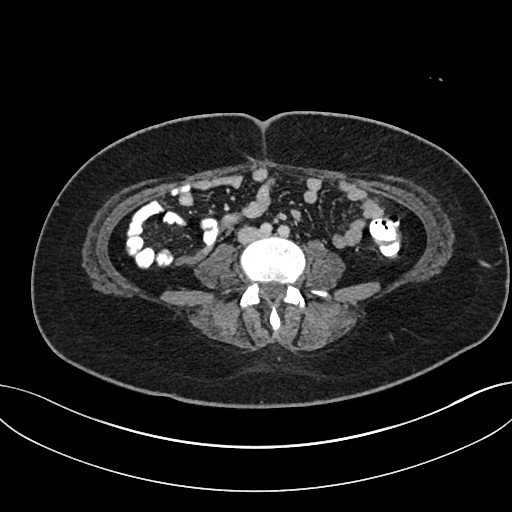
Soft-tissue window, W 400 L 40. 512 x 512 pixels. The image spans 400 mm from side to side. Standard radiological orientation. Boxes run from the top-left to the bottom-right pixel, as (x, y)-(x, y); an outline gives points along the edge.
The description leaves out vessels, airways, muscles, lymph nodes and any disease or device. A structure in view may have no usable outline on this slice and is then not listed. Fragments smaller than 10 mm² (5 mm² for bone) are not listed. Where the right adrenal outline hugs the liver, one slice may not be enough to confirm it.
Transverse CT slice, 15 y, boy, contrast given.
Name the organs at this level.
Small intestine and large intestine.
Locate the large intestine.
Outline (392, 213) (398, 213) (400, 215) (400, 221) (398, 226) (401, 233) (401, 245) (399, 252) (395, 257) (387, 258) (381, 253) (371, 236) (369, 232) (369, 224) (374, 219) (382, 218).
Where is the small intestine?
Outline (270, 178) (274, 178) (276, 181) (269, 190) (270, 203) (266, 210) (257, 217) (246, 218) (229, 226) (215, 240) (210, 252) (197, 263) (177, 266) (170, 264) (160, 267) (153, 261) (148, 267) (142, 268) (137, 265) (134, 257) (127, 253) (127, 230) (133, 214) (142, 206) (157, 200) (166, 210) (177, 214) (186, 223) (186, 225) (178, 225) (174, 221) (172, 224) (163, 221) (165, 210) (152, 214) (142, 223) (142, 232) (139, 235) (143, 240) (142, 249) (149, 247) (157, 253) (165, 248) (176, 258) (194, 255) (206, 244) (202, 237) (204, 230) (199, 222) (211, 218) (219, 221) (227, 214) (240, 212) (256, 199) (259, 187); outline (237, 175) (242, 176) (238, 187) (234, 187) (230, 184) (220, 184) (209, 189) (198, 189) (190, 187) (189, 189) (192, 195) (193, 204) (189, 206) (179, 203) (178, 193) (175, 195) (172, 195) (170, 193) (170, 191) (173, 188) (189, 182) (197, 180) (212, 180); outline (258, 168) (264, 168) (267, 174) (266, 177) (260, 181) (255, 180) (252, 175) (252, 172); (291, 210)-(300, 221); outline (309, 177) (320, 180) (321, 184) (320, 188) (315, 191) (317, 197) (316, 200) (312, 203) (307, 202) (303, 196) (303, 194) (307, 190) (307, 178); outline (338, 180) (352, 183) (366, 193) (384, 212) (383, 216) (369, 218) (365, 221) (366, 225) (362, 229) (361, 239) (359, 242) (353, 246) (346, 245) (342, 248) (336, 248) (334, 246) (332, 242) (333, 234) (337, 233) (341, 236) (344, 236) (346, 231) (350, 229) (351, 224) (363, 216) (364, 210) (361, 207) (360, 200) (351, 200) (348, 198) (348, 193) (338, 186).
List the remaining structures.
- Skeleton: outline (265, 238) (281, 238) (293, 243) (300, 249) (303, 254) (304, 265) (301, 273) (293, 282) (282, 282) (279, 279) (253, 280) (246, 273) (241, 261) (244, 251) (252, 243); outline (253, 284) (256, 284) (258, 287) (258, 302) (248, 304) (245, 306) (241, 305) (241, 299) (243, 294); (270, 308)-(279, 329); outline (289, 286) (296, 288) (298, 290) (303, 298) (304, 302) (302, 306) (298, 302) (295, 304) (284, 300); (313, 290)-(325, 295)
- Outer skin contour: outline (294, 111) (348, 114) (396, 126) (440, 147) (470, 173) (495, 213) (510, 255) (510, 294) (494, 329) (472, 349) (414, 379) (362, 397) (310, 407) (230, 409) (193, 405) (114, 385) (63, 361) (38, 328) (30, 283) (34, 253) (46, 217) (76, 171) (113, 142) (169, 120) (223, 112) (263, 119)